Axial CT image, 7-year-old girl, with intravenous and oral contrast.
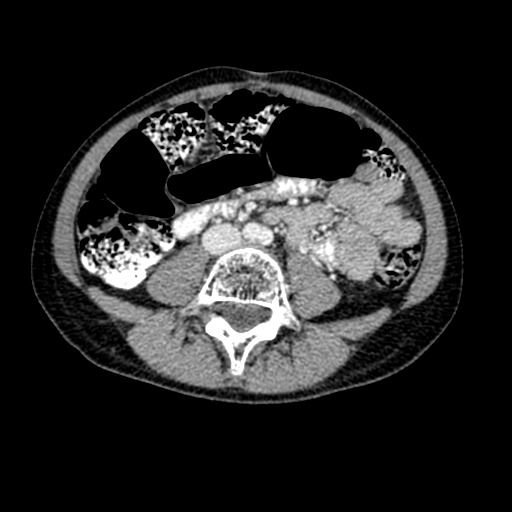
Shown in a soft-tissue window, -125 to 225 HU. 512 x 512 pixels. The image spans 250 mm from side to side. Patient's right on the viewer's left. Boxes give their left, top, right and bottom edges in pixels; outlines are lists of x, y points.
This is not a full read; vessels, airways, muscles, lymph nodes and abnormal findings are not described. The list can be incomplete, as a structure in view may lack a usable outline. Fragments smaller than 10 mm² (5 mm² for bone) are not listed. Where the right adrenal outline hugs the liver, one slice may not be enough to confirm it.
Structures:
[{"structure": "small intestine", "location": ["outline (364, 165) (399, 185) (403, 201) (419, 228) (419, 238) (413, 243) (379, 244) (373, 270) (364, 280) (347, 277) (338, 269) (331, 241) (342, 211) (320, 198) (253, 200) (229, 219) (211, 219) (192, 238) (180, 239) (174, 233) (173, 222) (180, 212) (229, 192) (281, 176) (340, 182) (353, 176)"]},
{"structure": "large intestine", "location": ["outline (240, 88) (272, 92) (344, 112) (370, 126) (386, 141) (413, 180) (426, 218) (423, 255) (407, 283) (396, 289) (380, 285) (376, 278) (376, 265) (384, 246) (415, 245) (422, 237) (422, 226) (404, 186) (368, 161) (361, 162) (352, 173) (336, 179) (277, 173) (181, 208) (170, 221) (173, 244) (146, 277) (132, 288) (116, 287) (93, 277) (84, 269) (76, 249) (76, 217) (84, 193) (110, 149) (144, 117) (155, 111)"]},
{"structure": "bones", "location": ["outline (243, 248) (261, 251) (276, 263) (289, 287) (287, 299) (293, 305) (292, 313) (301, 324) (292, 328) (280, 323) (275, 336) (255, 343) (246, 355) (243, 369) (234, 373) (224, 343) (208, 333) (206, 325) (221, 318) (234, 331) (243, 333) (270, 321) (274, 316) (273, 310) (259, 303) (227, 299) (204, 304) (194, 312) (190, 303) (200, 293) (214, 264) (225, 254)"]},
{"structure": "skin surface", "location": ["outline (213, 66) (263, 72) (299, 71) (337, 82) (367, 99) (398, 124) (437, 170) (449, 192) (459, 223) (463, 249) (462, 288) (449, 324) (432, 346) (410, 366) (376, 383) (310, 401) (282, 405) (227, 404) (187, 397) (106, 371) (74, 349) (45, 314) (32, 285) (32, 243) (46, 198) (67, 161) (94, 130) (129, 103) (174, 78)"]}]